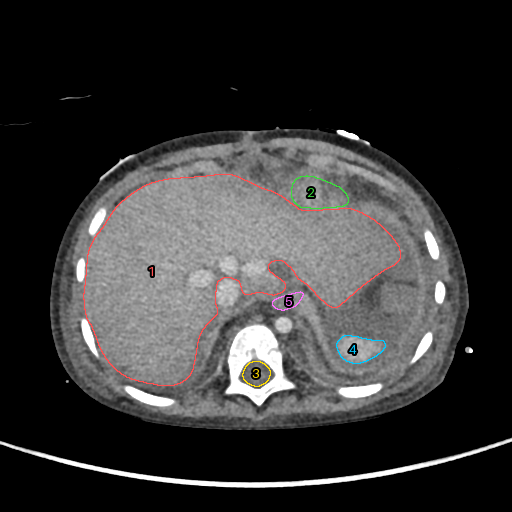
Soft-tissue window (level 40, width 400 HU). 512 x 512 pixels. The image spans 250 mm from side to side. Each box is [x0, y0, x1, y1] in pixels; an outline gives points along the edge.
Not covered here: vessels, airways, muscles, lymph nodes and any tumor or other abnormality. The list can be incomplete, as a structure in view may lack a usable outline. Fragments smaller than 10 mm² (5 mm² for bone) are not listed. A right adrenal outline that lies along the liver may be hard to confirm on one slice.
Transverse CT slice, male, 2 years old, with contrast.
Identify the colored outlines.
1: liver
2: heart
3: vertebral canal
4: spleen
5: esophagus
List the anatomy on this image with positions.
- Vertebral canal: [242, 361, 270, 386]
- Heart: [291, 175, 348, 208]; area 3.6 cm²
- Esophagus: [272, 291, 303, 310]
- Liver: outline 214,174 238,176 281,195 302,210 351,208 362,212 392,236 399,246 400,258 337,307 321,300 281,260 268,265 269,270 285,283 284,290 274,295 262,292 244,294 237,280 224,277 216,285 217,314 199,336 190,375 174,385 157,385 126,377 105,358 86,318 83,293 89,247 115,207 142,186 168,178; area 90.3 cm²
- Spleen: [336, 335, 385, 363]; area 2.5 cm²
- Large bowel: [380, 254, 418, 317]; area 4.5 cm²
- Bone: [76, 261, 83, 279]; [82, 321, 95, 350]; [90, 210, 104, 232]; [127, 387, 171, 405]; outline 250,326 263,326 272,334 276,342 275,349 281,356 282,375 291,384 288,388 271,392 260,403 256,403 243,393 230,393 228,391 231,383 229,357 232,343 240,331 with a hole 251,359 263,360 275,373 268,383 258,389 242,383 238,378 243,365; [340, 384, 379, 397]; [414, 334, 431, 358]; [425, 233, 438, 257]; [435, 283, 444, 302]
- Body surface (skin): outline 268,128 321,128 345,140 374,146 406,168 437,203 457,243 467,281 463,333 447,372 428,393 406,407 371,419 317,427 180,427 131,417 99,403 83,391 64,368 50,324 54,263 76,209 99,179 141,150 190,134